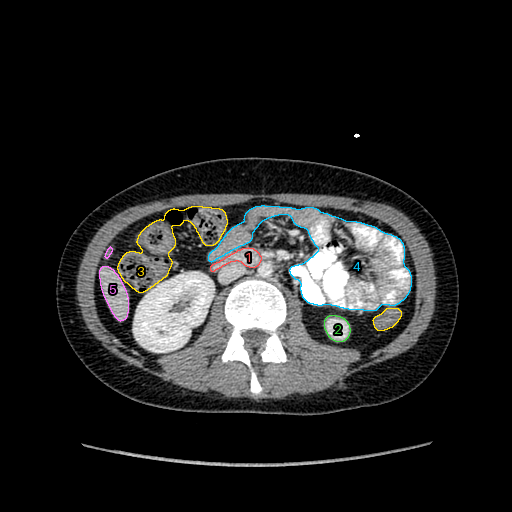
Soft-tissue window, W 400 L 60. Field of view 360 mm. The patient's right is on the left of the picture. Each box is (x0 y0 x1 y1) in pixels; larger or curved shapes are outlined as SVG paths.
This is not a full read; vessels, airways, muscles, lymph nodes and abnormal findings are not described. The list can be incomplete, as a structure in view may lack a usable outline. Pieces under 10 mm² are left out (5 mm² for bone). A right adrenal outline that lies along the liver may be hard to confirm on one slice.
Transverse CT slice, girl, 13 years old, IV and oral contrast given.
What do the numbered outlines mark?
1: duodenum
2: left kidney
3: large intestine
4: small intestine
5: liver
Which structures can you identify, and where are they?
Liver: (99 266 128 321); (104 246 112 258); 5.6 cm²
Duodenum: outline M248 247L256 250L261 256V260L257 266L249 267L244 265L240 261L236 260L231 261L214 271L210 270V266L212 264L218 262L237 250Z; 3.1 cm²
Small intestine: outline M261 205L296 209L313 207L396 236L403 243V262L411 275L408 294L399 303L382 304L376 310L307 302L302 297L300 282L289 269L306 261L318 248L308 231L296 225L287 214L263 220L249 242L209 261V253L226 233L244 220L249 209Z; 51.7 cm²
Large intestine: outline M191 206L219 208L225 212L227 224L219 240L213 245H205L189 221L184 220L180 225H173L171 227L175 245L168 253L172 263L167 275L147 290L136 291L118 272L120 259L126 252L142 251L136 241L146 226L156 220H162L170 209L183 210Z; (372 308 401 330); 23.2 cm²
Right kidney: outline M191 270L205 273L214 284L213 298L203 321L191 329L187 341L174 351L155 353L145 349L133 334L134 315L140 300L162 282Z; 23.5 cm²
Left kidney: (324 315 350 341); 2.8 cm²
Bones: outline M252 279L269 283L281 293L285 302V319L271 332L256 327L240 330L239 334L244 341L243 347L248 354L249 364L239 360L225 362L222 360V355L234 331V326L225 316L226 300L234 288Z; (250 373 261 393); (261 335 286 363)
Skin surface: outline M223 158L305 160L363 172L404 191L435 219L453 254L459 298L449 343L434 369L418 386L387 403L326 415L196 413L155 407L125 397L99 380L84 365L66 338L56 303L58 267L75 229L96 207L139 181L181 166Z